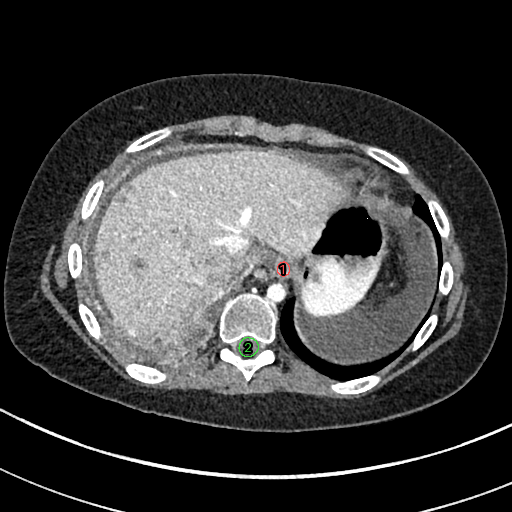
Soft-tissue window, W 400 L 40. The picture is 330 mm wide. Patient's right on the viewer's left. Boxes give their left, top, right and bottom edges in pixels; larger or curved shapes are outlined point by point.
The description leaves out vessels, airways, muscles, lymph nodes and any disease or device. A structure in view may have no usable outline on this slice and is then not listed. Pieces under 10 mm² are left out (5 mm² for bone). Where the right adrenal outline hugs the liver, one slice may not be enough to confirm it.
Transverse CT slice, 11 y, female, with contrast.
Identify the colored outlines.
1: esophagus
2: spinal canal
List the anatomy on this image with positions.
Liver: outline (240, 151) (264, 151) (290, 158) (351, 193) (327, 214) (303, 256) (292, 257) (263, 242) (255, 243) (206, 303) (194, 326) (179, 339) (162, 343) (133, 336) (113, 318) (95, 276) (95, 246) (110, 201) (133, 178) (161, 164) (192, 156); 123.1 cm²
Spinal canal: outline (245, 337) (253, 338) (256, 340) (258, 344) (257, 351) (251, 356) (242, 355) (238, 348) (240, 341)
Esophagus: left=277, top=261, right=289, bottom=276
Left lung: outline (291, 299) (293, 300) (293, 326) (297, 336) (310, 352) (322, 360) (339, 366) (354, 366) (371, 363) (394, 354) (396, 355) (377, 371) (362, 377) (342, 380) (325, 375) (300, 358) (290, 348) (282, 335) (280, 329) (280, 316) (284, 305); outline (417, 197) (420, 197) (424, 201) (424, 202) (427, 206) (427, 208) (429, 210) (429, 213) (431, 216) (431, 219) (433, 221) (433, 224) (434, 225) (434, 230) (435, 231) (434, 232) (436, 234) (436, 237) (435, 233) (432, 230) (430, 226) (418, 215) (417, 215) (413, 210) (414, 202) (416, 200) (416, 198); 9.4 cm²
Stomach: outline (350, 200) (364, 202) (384, 219) (387, 243) (383, 265) (367, 296) (353, 310) (332, 318) (310, 317) (300, 303) (298, 266) (328, 215); 32.3 cm²
Heart: outline (350, 160) (358, 161) (365, 164) (370, 171) (369, 181) (367, 185) (362, 189) (350, 188) (344, 183) (338, 174) (337, 171) (339, 166) (342, 163); 3.2 cm²
Bones: outline (73, 244) (76, 244) (81, 251) (81, 270) (76, 276) (73, 276) (71, 274) (68, 265) (68, 251); outline (81, 305) (85, 306) (94, 316) (99, 326) (99, 335) (97, 337) (93, 336) (86, 328) (80, 316); outline (97, 182) (102, 182) (103, 184) (99, 198) (92, 212) (87, 217) (83, 217) (82, 205) (89, 190); outline (131, 364) (139, 364) (153, 368) (162, 373) (164, 375) (164, 378) (156, 383) (147, 383) (136, 379) (131, 376) (127, 371) (128, 366); outline (166, 129) (168, 130) (168, 133) (164, 137) (150, 145) (136, 151) (128, 150) (129, 147) (135, 141) (143, 136); outline (246, 294) (251, 294) (265, 300) (273, 313) (275, 320) (273, 338) (267, 343) (251, 335) (244, 335) (229, 342) (225, 341) (220, 335) (221, 319) (227, 304); outline (224, 349) (229, 350) (243, 360) (253, 360) (265, 350) (269, 350) (273, 354) (273, 360) (270, 363) (259, 367) (247, 379) (236, 366) (222, 359) (220, 354); outline (367, 376) (375, 376) (378, 378) (378, 381) (372, 387) (365, 391) (359, 393) (339, 393) (333, 389) (333, 386) (335, 384) (344, 383); outline (373, 148) (386, 152) (399, 160) (407, 169) (406, 172) (403, 173) (397, 171) (379, 161) (371, 155) (369, 151); outline (431, 316) (434, 316) (436, 318) (435, 326) (425, 341) (420, 346) (415, 348) (414, 340) (421, 328); outline (431, 202) (437, 203) (447, 218) (449, 230) (447, 235) (445, 236) (443, 236) (439, 232) (436, 226) (429, 207) (429, 204); outline (446, 263) (449, 264) (451, 267) (453, 273) (453, 280) (449, 290) (446, 293) (444, 293) (440, 290) (440, 276) (442, 268)
Skin surface: outline (194, 74) (268, 74) (371, 92) (428, 119) (472, 158) (485, 176) (497, 204) (510, 257) (510, 283) (493, 345) (476, 373) (460, 389) (437, 405) (373, 425) (308, 433) (259, 433) (189, 423) (137, 411) (65, 383) (19, 352) (1, 313) (1, 279) (16, 218) (44, 158) (73, 122) (103, 100) (141, 84)